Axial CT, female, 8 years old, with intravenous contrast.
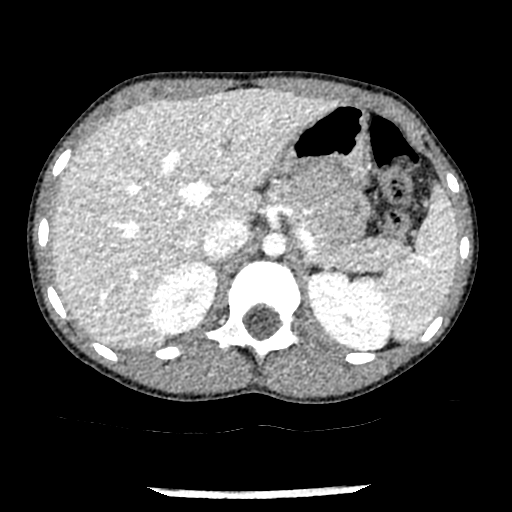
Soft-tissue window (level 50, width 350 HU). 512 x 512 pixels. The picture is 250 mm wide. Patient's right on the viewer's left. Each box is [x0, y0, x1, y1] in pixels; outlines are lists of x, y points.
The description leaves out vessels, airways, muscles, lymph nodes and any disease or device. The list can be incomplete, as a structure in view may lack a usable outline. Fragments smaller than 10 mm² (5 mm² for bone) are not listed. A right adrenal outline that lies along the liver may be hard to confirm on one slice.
Outlined structures:
[{"structure": "spinal canal", "location": ["[243, 304, 279, 340]"]},
{"structure": "liver", "location": ["outline 251,88 272,88 332,100 337,105 300,127 269,164 253,215 248,219 226,215 214,220 202,236 205,260 180,263 153,284 147,295 144,315 148,329 161,338 157,345 123,348 93,338 68,311 54,265 56,195 74,154 98,129 144,102 188,100"]},
{"structure": "spleen", "location": ["outline 432,180 446,193 455,215 455,271 445,299 431,322 415,337 400,341 392,336 390,305 375,278 416,250 418,231 430,205"]},
{"structure": "stomach", "location": ["outline 341,105 356,105 365,111 364,133 368,150 368,162 365,167 368,177 366,184 351,180 333,160 298,162 290,157 281,156 297,132"]},
{"structure": "pancreas", "location": ["outline 278,184 282,184 291,188 295,192 303,212 304,222 302,224 290,224 289,220 294,215 294,210 290,205 266,205 264,203 264,196 267,188 270,185", "outline 314,237 327,241 344,242 362,237 378,237 407,245 411,250 389,267 380,271 333,270 320,267 320,262 315,257 318,249 313,241"]},
{"structure": "duodenum", "location": ["[270, 159, 295, 176]"]},
{"structure": "small intestine", "location": ["outline 309,162 336,164 349,181 366,193 371,204 371,214 367,229 362,235 352,239 329,239 309,231 296,190 282,181 296,172 298,164"]},
{"structure": "large intestine", "location": ["outline 373,112 393,120 422,159 420,167 412,175 415,196 409,211 412,228 407,233 406,242 380,234 381,218 388,209 388,204 381,196 372,174 367,119"]},
{"structure": "left adrenal gland", "location": ["[304, 256, 317, 270]"]},
{"structure": "right kidney", "location": ["outline 197,263 210,264 215,270 217,279 213,299 207,312 198,324 187,331 168,335 154,332 147,318 148,302 154,286 173,269 185,264"]},
{"structure": "left kidney", "location": ["outline 319,271 338,272 349,278 368,275 377,283 387,302 391,322 389,338 382,347 353,350 338,343 322,328 312,311 308,293 308,278"]},
{"structure": "bones", "location": ["[38, 219, 48, 246]", "[47, 286, 65, 317]", "[53, 149, 70, 175]", "[93, 343, 117, 360]", "[156, 346, 179, 359]", "outline 261,261 285,266 295,280 300,299 291,315 289,329 296,340 285,348 272,349 262,355 249,344 229,344 221,347 216,339 208,337 206,333 217,330 228,320 228,293 239,272 248,264 with a hole 258,302 272,306 280,314 283,322 272,336 262,341 254,339 242,323 244,313", "[346, 352, 374, 364]", "[421, 317, 442, 341]", "[447, 173, 458, 192]", "[459, 237, 469, 258]"]},
{"structure": "skin surface", "location": ["outline 273,70 325,73 380,86 405,99 427,123 461,172 471,195 477,222 475,274 457,319 426,356 398,376 361,395 330,403 297,403 259,394 202,401 170,400 142,393 96,371 70,352 54,334 40,310 32,285 27,249 28,214 36,182 48,156 69,127 96,99 129,78 167,71"]}]